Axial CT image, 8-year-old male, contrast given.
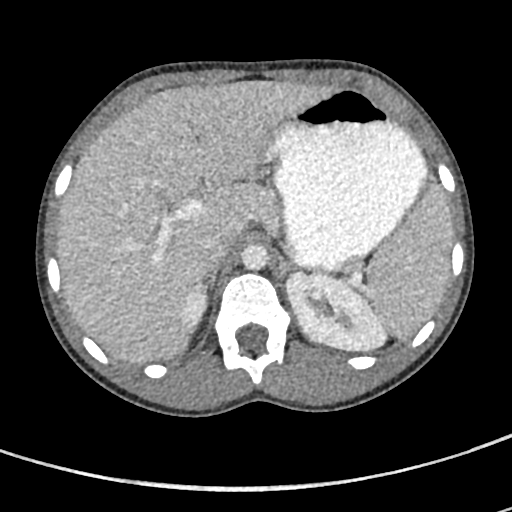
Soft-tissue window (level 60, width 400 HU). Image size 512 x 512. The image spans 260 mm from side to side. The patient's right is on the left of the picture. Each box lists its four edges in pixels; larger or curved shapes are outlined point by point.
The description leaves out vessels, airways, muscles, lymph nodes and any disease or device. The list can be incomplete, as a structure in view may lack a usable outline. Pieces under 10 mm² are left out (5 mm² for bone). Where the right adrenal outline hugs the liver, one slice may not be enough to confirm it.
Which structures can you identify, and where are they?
[{"structure": "liver", "location": ["outline (248, 81) (331, 85) (340, 89) (295, 112) (269, 138) (248, 185) (241, 231) (222, 261) (184, 294) (179, 323) (189, 337) (185, 351) (177, 357) (153, 362) (129, 363) (117, 359) (91, 338) (66, 305) (56, 254) (58, 213) (66, 189) (96, 141) (147, 98) (171, 89)"]},
{"structure": "right kidney", "location": ["outline (199, 282) (202, 283) (206, 289) (207, 304) (199, 323) (192, 332) (189, 332) (183, 325) (181, 321) (181, 316) (189, 290)"]},
{"structure": "right adrenal gland", "location": ["left=209, top=269, right=217, bottom=291"]},
{"structure": "spinal canal", "location": ["outline (248, 325) (259, 326) (263, 329) (264, 332) (264, 340) (262, 344) (254, 349) (247, 348) (240, 339) (240, 331)"]},
{"structure": "stomach", "location": ["outline (343, 87) (368, 95) (415, 137) (425, 156) (427, 174) (414, 204) (360, 266) (339, 272) (307, 269) (292, 263) (284, 253) (279, 197) (271, 182) (271, 166) (263, 159) (273, 135) (284, 123) (305, 108) (338, 93)"]},
{"structure": "left adrenal gland", "location": ["left=279, top=255, right=292, bottom=277"]},
{"structure": "left kidney", "location": ["outline (298, 271) (325, 274) (353, 289) (381, 322) (387, 335) (386, 344) (368, 351) (349, 351) (309, 340) (300, 329) (286, 295) (286, 278)"]},
{"structure": "spleen", "location": ["outline (430, 182) (443, 188) (449, 206) (453, 228) (451, 257) (437, 309) (413, 335) (402, 338) (387, 330) (375, 309) (368, 268) (375, 252) (416, 206)"]},
{"structure": "bones", "location": ["left=48, top=259, right=60, bottom=290", "left=55, top=165, right=71, bottom=195", "left=83, top=337, right=107, bottom=363", "left=145, top=365, right=166, bottom=378", "outline (243, 275) (266, 279) (275, 290) (279, 304) (289, 316) (282, 360) (280, 363) (275, 360) (265, 366) (258, 383) (253, 381) (244, 368) (226, 367) (215, 327) (226, 286) (234, 278) with a hole (250, 321) (265, 326) (269, 333) (266, 342) (269, 353) (256, 360) (238, 354) (234, 336) (240, 326)", "left=348, top=356, right=374, bottom=369", "left=412, top=321, right=434, bottom=346", "left=439, top=165, right=454, bottom=191", "left=452, top=244, right=463, bottom=274"]},
{"structure": "skin surface", "location": ["outline (284, 59) (335, 59) (370, 66) (397, 82) (433, 120) (459, 166) (471, 212) (473, 273) (463, 309) (444, 343) (419, 370) (389, 391) (352, 407) (309, 412) (268, 403) (251, 403) (215, 415) (183, 417) (134, 405) (108, 391) (81, 370) (61, 346) (46, 317) (36, 278) (35, 246) (38, 212) (50, 170) (88, 113) (117, 85) (142, 70) (174, 62)"]}]